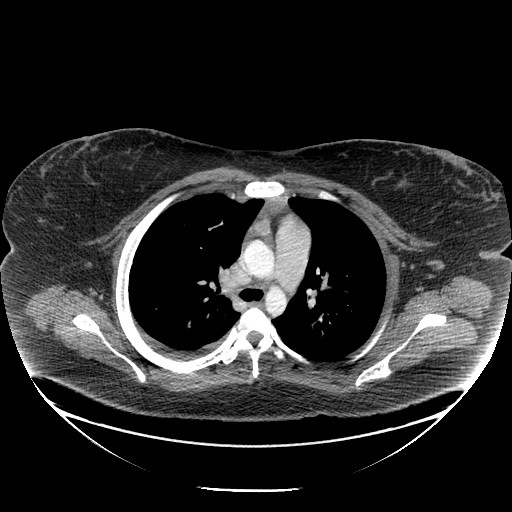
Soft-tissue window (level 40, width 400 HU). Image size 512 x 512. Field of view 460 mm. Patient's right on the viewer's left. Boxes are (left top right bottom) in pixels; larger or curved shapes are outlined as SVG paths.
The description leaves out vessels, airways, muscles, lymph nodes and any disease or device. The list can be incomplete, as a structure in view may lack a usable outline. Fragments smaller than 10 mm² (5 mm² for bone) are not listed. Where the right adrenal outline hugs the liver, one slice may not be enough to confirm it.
Axial CT image, female aged 15, with intravenous contrast.
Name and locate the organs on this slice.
- Spinal canal: outline M253 331L259 332L261 336L260 340L257 343H251L247 339V334Z
- Right lung: outline M203 194H221L239 204L249 200H261L262 204L244 233L235 261L227 267L219 264L215 280L200 279L196 282L199 286L207 284L216 296L227 298L238 318L217 339L194 349H179L159 341L139 323L131 307L129 280L138 247L155 220L171 206Z; about 109.1 cm² on this slice
- Left lung: outline M293 198L325 200L345 208L364 223L381 254L385 290L377 321L361 345L337 359H313L295 351L283 341L273 322L285 312L297 294L313 248V232L291 207L289 202Z with a hole M317 265L322 274L327 269L331 273L329 284L332 288L321 292L317 304L309 310L305 291L307 287L319 286L320 279L314 273Z with a hole M323 311V322L311 327L310 324Z; about 91.8 cm² on this slice
- Right breast: outline M135 128L151 129L212 146L224 153L227 162L193 171L159 187L88 239L34 248H13L9 245L3 229L6 193L13 180L30 163L68 140Z; about 127.7 cm² on this slice
- Left breast: outline M344 139L387 140L438 148L494 173L502 184L506 201L511 227L508 245L492 256L460 257L443 245L416 235L354 187L316 175L300 166L299 158L308 146Z; about 119.5 cm² on this slice
- Skeleton: outline M79 314H84L93 320L98 326L103 336V339L95 332L81 330L72 321Z; outline M105 341L109 344L111 348L131 361L142 372L144 375L143 381L139 379L133 367L123 357L117 355L104 342Z; outline M169 198L172 199L140 238L128 272V306L132 322L142 340L164 358L176 362H189L213 352L233 328L238 332L240 330L238 326L242 315L251 308H257L269 320L280 341L302 359L290 354L273 339L270 346L258 356V374L255 377L252 372V358L247 348L239 349L236 356L227 363L221 359L189 373H180L146 358L131 343L120 324L116 307V281L120 258L125 243L136 226L149 212Z with a hole M251 330L264 335L257 351L252 349L246 339Z; outline M252 182H277L282 186L284 190L277 196H250L246 193L245 190L247 186Z; (275 350 282 357); (321 193 331 197); outline M405 342L406 344L388 360L387 365L390 371L389 374L384 377H377L369 379L367 381H362L359 385L356 384L357 379L365 370L369 369L378 363Z; outline M377 336L378 337L372 346L365 353L357 357Z; outline M427 314H438L445 316V325L428 326L413 334L420 320L423 316Z
- Outer skin contour: outline M120 128H150L237 150H291L321 144L322 141L333 142L334 139L395 140L448 150L494 172L503 184L501 187L505 191L503 194L511 224V244L507 252L511 258V282L498 339L486 366L444 415L430 424L408 422L319 437L245 441L159 433L95 418L77 421L67 418L29 374L11 330L2 296L0 272V262L8 250L1 228L3 202L8 186L42 153L68 140Z